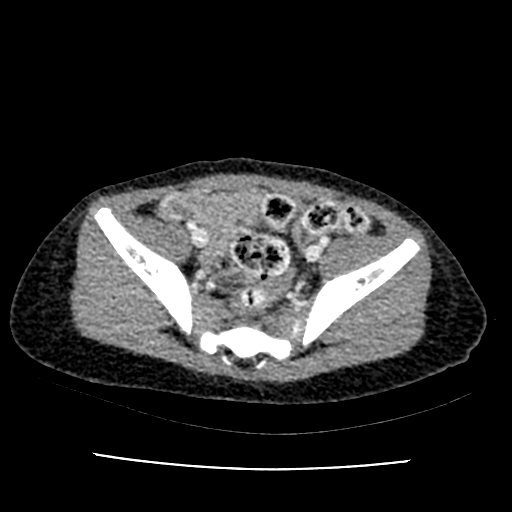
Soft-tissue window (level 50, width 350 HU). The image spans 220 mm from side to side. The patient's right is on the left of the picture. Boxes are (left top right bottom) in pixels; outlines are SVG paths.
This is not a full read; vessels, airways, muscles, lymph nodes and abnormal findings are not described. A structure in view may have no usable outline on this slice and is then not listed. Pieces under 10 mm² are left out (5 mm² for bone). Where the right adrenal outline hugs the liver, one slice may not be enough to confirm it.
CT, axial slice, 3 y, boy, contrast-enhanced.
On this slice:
The small bowel is at outline M254 187L264 189L259 202L258 223L236 226L231 231L227 244L229 255L243 280L236 287L225 289L214 283L200 264L199 255L212 240L209 232L193 219L161 218L157 215L156 207L167 193L178 189L216 194Z; outline M292 265L295 266L297 271L295 277L278 299L271 306H269L267 304V300L270 293L284 280Z. Large bowel at outline M241 226L281 238L289 246L290 257L287 271L279 283L269 291L259 284L247 283L243 273L232 258L230 240L235 229Z; outline M269 193L283 194L298 201L303 205L300 213L320 199L353 202L367 214L370 220L369 230L360 236L328 230L301 247L292 236L291 224L280 233L270 229L263 222L260 211L261 202Z. The rectum is at (234 285 266 314). Bone at outline M103 207L110 210L115 219L133 238L173 263L180 271L191 298L192 321L188 333L116 251L94 217Z; outline M239 327L256 329L272 338L287 340L291 347L288 355L280 359L267 351H259L250 356H239L223 343L218 344L213 353H209L201 347L200 342L204 333L210 332L219 335L222 332Z; (222 356 229 363); outline M406 239H412L419 247L413 256L391 277L343 311L314 339L304 344L303 336L309 313L324 285L336 277L377 261Z. The body surface (skin) is at outline M224 158H253L329 170L372 186L415 212L454 255L481 301L485 321L472 351L444 371L383 393L331 403L274 405L97 385L54 371L23 350L11 324L14 293L38 246L78 202L111 184L191 162Z.